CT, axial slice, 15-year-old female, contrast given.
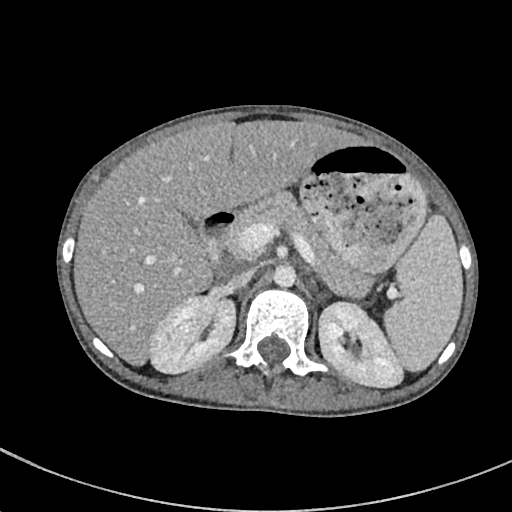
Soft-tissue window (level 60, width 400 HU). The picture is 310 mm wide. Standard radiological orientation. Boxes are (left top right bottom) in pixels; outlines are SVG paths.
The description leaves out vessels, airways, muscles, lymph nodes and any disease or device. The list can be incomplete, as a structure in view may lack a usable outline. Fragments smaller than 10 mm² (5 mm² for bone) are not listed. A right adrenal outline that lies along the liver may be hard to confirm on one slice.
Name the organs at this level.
Liver, right kidney, gallbladder, duodenum, pancreas, spinal canal, stomach, left kidney and spleen.
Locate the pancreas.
Outline M280 191H288L294 197L307 220L341 261L363 274L375 277L374 284L363 297L347 299L338 295L314 269L315 252L310 244L301 235L290 233L270 223H251L237 237L238 245L244 251L265 246L263 253L255 260L238 259L225 248L226 234L236 224L238 212Z.
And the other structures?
- Liver: outline M256 121L318 124L350 132L365 141L341 142L316 151L293 180L257 197L208 211L201 217L188 214L186 223L201 236L205 257L213 272L212 280L201 291L180 299L164 311L149 332L145 361L138 365L128 363L91 326L76 292L75 254L82 218L92 195L121 160L146 144L200 126Z
- Right kidney: outline M197 296L225 298L234 303L235 324L229 343L210 359L188 371L172 374L157 369L152 364L149 353V339L153 329L171 308Z
- Gallbladder: (187 216 201 228)
- Duodenum: outline M226 209H231L234 211L236 215V220L234 224L224 234L220 250L219 264L216 268H214L206 253L204 246L203 234L201 231L203 225L202 219L209 213Z
- Spinal canal: outline M272 341L280 343L284 349V354L282 358L279 361L273 363L266 360L263 355V348Z
- Stomach: outline M352 143L380 145L398 155L415 174L427 200L420 230L394 264L382 273L362 271L341 257L310 219L301 201L302 179L312 157L328 148Z
- Left kidney: outline M335 302L358 306L376 323L401 366L403 377L399 383L383 388L362 385L329 365L321 350L318 322L323 310Z
- Spleen: outline M435 214L445 218L455 240L461 267L462 303L455 327L441 351L422 369L410 371L402 364L390 341L384 315L402 296L397 279L400 261Z
- Skeleton: (63 239 73 261); (94 338 112 356); outline M268 290L291 293L305 304L308 324L303 350L310 361L324 365L327 369L325 371L312 370L301 375L285 367L283 361L290 354V347L275 331L262 338L256 346L265 364L259 362L249 366L240 365L236 362V358L230 355L246 338V320L252 302L259 294Z; (439 343 454 363); (460 246 470 268)
- Outer skin contour: outline M245 104L303 106L363 122L413 152L451 193L475 247L477 298L469 335L459 357L447 374L423 395L389 409L342 417L196 407L147 397L127 389L105 374L81 346L62 300L56 270L62 222L80 181L113 150L155 126L203 110Z